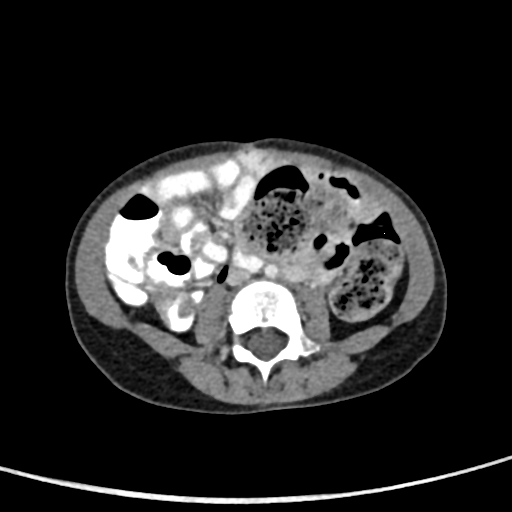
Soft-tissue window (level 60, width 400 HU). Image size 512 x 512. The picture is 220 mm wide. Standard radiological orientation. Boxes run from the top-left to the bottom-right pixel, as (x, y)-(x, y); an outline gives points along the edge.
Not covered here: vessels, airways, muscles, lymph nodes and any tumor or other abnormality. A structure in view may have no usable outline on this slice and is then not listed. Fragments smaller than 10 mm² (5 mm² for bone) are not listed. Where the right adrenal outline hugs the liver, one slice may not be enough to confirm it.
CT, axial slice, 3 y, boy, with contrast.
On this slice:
[{"structure": "large bowel", "location": ["outline (136, 191) (142, 191) (157, 201) (164, 213) (164, 222) (156, 233) (156, 247) (145, 261) (147, 284) (156, 289) (204, 291) (193, 322) (185, 332) (171, 331) (150, 301) (139, 306) (124, 303) (108, 282) (104, 263) (108, 230) (117, 210)", "(214, 262)-(229, 284)", "outline (285, 163) (301, 167) (320, 186) (345, 202) (386, 209) (393, 215) (404, 248) (402, 268) (391, 298) (370, 319) (344, 321) (335, 315) (328, 302) (330, 292) (353, 260) (350, 238) (357, 224) (355, 217) (340, 226) (319, 229) (291, 258) (265, 257) (252, 253) (242, 244) (236, 228) (238, 215) (252, 197) (258, 180)"]},
{"structure": "small bowel", "location": ["outline (248, 149) (278, 152) (298, 162) (345, 174) (359, 184) (369, 202) (364, 205) (343, 199) (300, 164) (284, 161) (256, 180) (250, 197) (234, 218) (235, 232) (242, 247) (263, 258) (292, 260) (302, 253) (317, 232) (340, 228) (354, 219) (355, 225) (348, 239) (352, 254) (349, 264) (332, 282) (322, 286) (312, 279) (292, 282) (280, 274) (275, 263) (267, 264) (254, 274) (233, 267) (226, 260) (216, 266) (211, 276) (189, 287) (174, 289) (151, 285) (147, 280) (146, 265) (158, 247) (158, 234) (166, 221) (166, 213) (162, 204) (142, 186) (168, 174) (210, 166)"]},
{"structure": "bone", "location": ["outline (259, 281) (278, 284) (291, 294) (302, 333) (316, 343) (315, 349) (307, 355) (300, 354) (293, 360) (285, 358) (275, 362) (265, 380) (255, 364) (239, 361) (225, 346) (231, 341) (266, 362) (273, 359) (288, 344) (289, 335) (274, 325) (257, 325) (237, 334) (232, 328) (229, 317) (236, 295) (246, 286)"]},
{"structure": "body surface (skin)", "location": ["outline (262, 138) (300, 140) (343, 152) (389, 178) (414, 201) (431, 228) (445, 271) (446, 312) (436, 343) (411, 370) (389, 385) (324, 405) (258, 413) (210, 414) (163, 407) (130, 395) (112, 383) (91, 361) (70, 321) (65, 293) (65, 264) (70, 240) (80, 217) (109, 183) (158, 153) (195, 142)"]}]